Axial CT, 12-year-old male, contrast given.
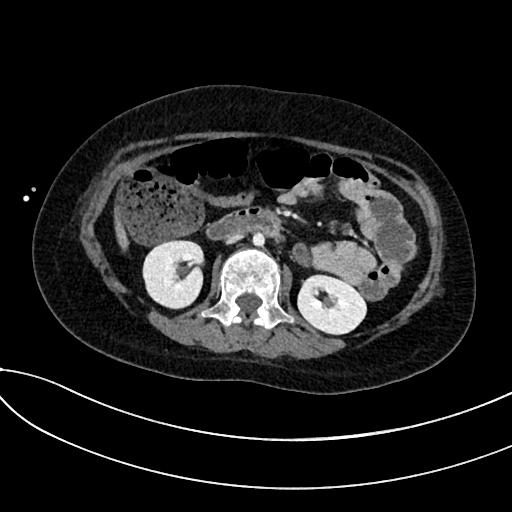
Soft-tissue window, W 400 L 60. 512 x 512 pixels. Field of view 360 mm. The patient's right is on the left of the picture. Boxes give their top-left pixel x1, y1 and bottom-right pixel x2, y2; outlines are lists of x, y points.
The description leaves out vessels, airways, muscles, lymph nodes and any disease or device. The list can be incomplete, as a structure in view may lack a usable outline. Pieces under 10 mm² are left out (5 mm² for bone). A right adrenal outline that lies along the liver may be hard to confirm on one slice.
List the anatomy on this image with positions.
Liver: outline [116, 208, 119, 213, 127, 238, 127, 251, 125, 254, 123, 254, 118, 247, 114, 231, 114, 210]. Large intestine: outline [159, 164, 170, 167, 173, 181, 203, 203, 205, 214, 196, 231, 148, 246, 130, 236, 120, 210, 114, 205, 114, 197, 126, 173]; outline [296, 242, 304, 244, 309, 250, 311, 255, 311, 262, 307, 267, 301, 265, 295, 259, 292, 253, 292, 247]. Right kidney: outline [176, 240, 194, 242, 200, 246, 203, 252, 201, 264, 192, 260, 178, 260, 174, 264, 175, 271, 181, 280, 195, 266, 199, 266, 203, 273, 202, 285, 197, 297, 189, 305, 180, 309, 169, 308, 156, 302, 149, 295, 142, 274, 144, 260, 149, 252, 161, 244]. The small intestine is at outline [230, 136, 240, 138, 249, 144, 248, 164, 244, 174, 223, 179, 204, 176, 199, 181, 200, 187, 212, 196, 232, 195, 247, 188, 255, 188, 260, 193, 253, 198, 250, 205, 218, 207, 204, 201, 175, 181, 169, 159, 170, 152, 190, 144]; outline [284, 146, 300, 146, 311, 153, 324, 152, 357, 160, 381, 182, 384, 190, 402, 204, 403, 216, 415, 231, 417, 255, 405, 265, 400, 283, 391, 288, 383, 299, 369, 302, 341, 277, 312, 266, 310, 246, 338, 240, 348, 240, 365, 248, 374, 256, 378, 266, 383, 261, 374, 243, 366, 239, 360, 229, 356, 219, 358, 206, 338, 190, 338, 176, 332, 174, 324, 181, 324, 197, 312, 194, 299, 196, 291, 205, 276, 201, 280, 193, 263, 183, 252, 159, 264, 148]. The duodenum is at outline [251, 206, 262, 206, 272, 210, 276, 214, 280, 223, 279, 232, 284, 236, 284, 242, 278, 243, 274, 237, 267, 237, 261, 230, 253, 233, 236, 233, 219, 240, 214, 240, 208, 237, 206, 234, 207, 229, 222, 216]. Spinal canal at outline [246, 293, 254, 294, 261, 300, 258, 307, 252, 311, 245, 311, 239, 306, 236, 301, 236, 299, 239, 296]. The left kidney is at outline [316, 274, 331, 276, 345, 282, 364, 300, 366, 304, 365, 315, 351, 331, 339, 335, 325, 333, 311, 325, 301, 314, 297, 305, 298, 294, 306, 279]. Skeleton: outline [245, 250, 261, 252, 275, 263, 279, 275, 277, 304, 291, 318, 289, 322, 279, 321, 271, 327, 256, 323, 262, 299, 253, 290, 243, 291, 235, 298, 235, 303, 239, 308, 238, 321, 227, 325, 215, 315, 204, 316, 201, 312, 214, 308, 220, 302, 224, 265, 232, 256]. Outer skin contour at outline [213, 84, 243, 84, 319, 94, 357, 104, 400, 128, 433, 159, 461, 205, 475, 268, 475, 301, 471, 320, 461, 340, 446, 357, 432, 367, 394, 383, 350, 393, 316, 395, 251, 381, 198, 381, 131, 367, 90, 349, 58, 321, 36, 281, 32, 240, 40, 207, 59, 171, 86, 139, 119, 114, 173, 92].